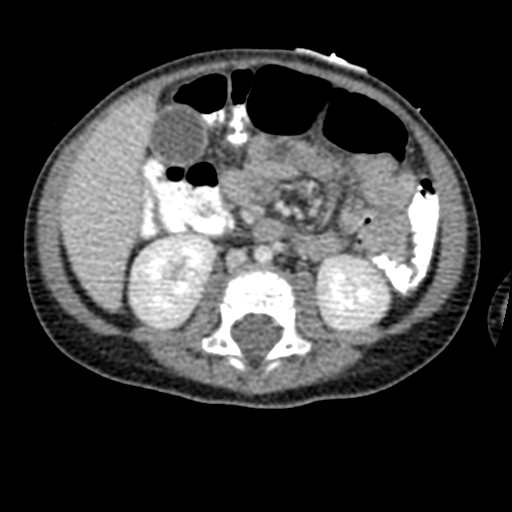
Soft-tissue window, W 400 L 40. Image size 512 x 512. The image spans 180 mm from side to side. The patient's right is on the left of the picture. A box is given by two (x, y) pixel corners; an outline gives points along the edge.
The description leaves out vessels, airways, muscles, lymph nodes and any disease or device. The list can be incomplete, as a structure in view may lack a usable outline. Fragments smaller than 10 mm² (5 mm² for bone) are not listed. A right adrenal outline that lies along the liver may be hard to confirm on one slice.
Axial CT, male under 2 years old, with intravenous and oral contrast.
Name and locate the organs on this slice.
| Label | Position |
|---|---|
| Liver | outline (154, 90) (158, 94) (147, 128) (146, 151) (139, 171) (137, 237) (125, 266) (121, 302) (111, 313) (87, 294) (72, 270) (62, 238) (60, 209) (72, 166) (89, 134) (117, 106) |
| Gallbladder | outline (172, 105) (179, 105) (193, 110) (201, 117) (207, 128) (207, 144) (203, 153) (186, 163) (170, 163) (159, 159) (149, 143) (148, 134) (155, 116) (162, 109) |
| Small intestine | outline (257, 135) (284, 141) (317, 142) (337, 155) (340, 172) (328, 184) (309, 174) (288, 179) (282, 184) (280, 194) (271, 201) (260, 205) (238, 204) (226, 196) (220, 169) (223, 166) (237, 169) (250, 142); outline (378, 156) (388, 157) (398, 169) (411, 170) (417, 175) (411, 196) (403, 208) (409, 223) (406, 255) (375, 248) (363, 230) (353, 234) (343, 250) (314, 261) (301, 256) (286, 237) (268, 242) (254, 240) (252, 228) (264, 217) (278, 219) (302, 234) (338, 230) (344, 202) (359, 187) (347, 159) |
| Large intestine | outline (149, 152) (159, 161) (174, 165) (185, 165) (206, 157) (215, 161) (221, 191) (235, 223) (234, 233) (229, 239) (217, 240) (189, 230) (139, 242) (142, 165); outline (264, 62) (279, 62) (330, 78) (387, 105) (411, 131) (412, 143) (405, 165) (400, 168) (384, 154) (348, 153) (316, 133) (298, 139) (258, 133) (243, 147) (235, 149) (224, 144) (222, 133) (210, 127) (197, 111) (168, 100) (177, 85) (187, 78); outline (424, 173) (432, 179) (439, 197) (438, 231) (433, 254) (421, 286) (411, 297) (403, 299) (394, 292) (382, 272) (367, 256) (353, 249) (350, 243) (357, 233) (363, 232) (377, 252) (390, 252) (405, 258) (409, 251) (411, 232) (406, 207) (414, 195) (419, 176) |
| Right kidney | outline (184, 232) (207, 236) (216, 245) (205, 290) (181, 326) (164, 330) (141, 323) (128, 304) (130, 267) (151, 241) |
| Left kidney | outline (340, 253) (355, 253) (369, 261) (381, 273) (391, 293) (391, 306) (384, 317) (375, 325) (358, 332) (344, 332) (329, 327) (320, 316) (316, 304) (315, 283) (320, 264) (324, 259) |
| Bones | outline (253, 272) (275, 274) (290, 287) (292, 307) (295, 310) (293, 329) (298, 338) (309, 344) (305, 352) (269, 359) (268, 354) (282, 338) (285, 328) (273, 316) (252, 311) (234, 320) (229, 327) (230, 337) (238, 347) (239, 355) (207, 351) (202, 346) (202, 341) (219, 330) (222, 325) (220, 306) (224, 302) (228, 284) (239, 276) |
| Skin surface | outline (223, 49) (295, 50) (309, 58) (328, 60) (332, 65) (369, 72) (434, 129) (458, 162) (478, 218) (480, 292) (473, 300) (463, 325) (449, 343) (405, 379) (362, 396) (287, 408) (251, 408) (201, 402) (121, 383) (95, 373) (64, 354) (42, 327) (26, 284) (23, 233) (30, 196) (47, 158) (91, 108) (130, 78) (173, 60) |